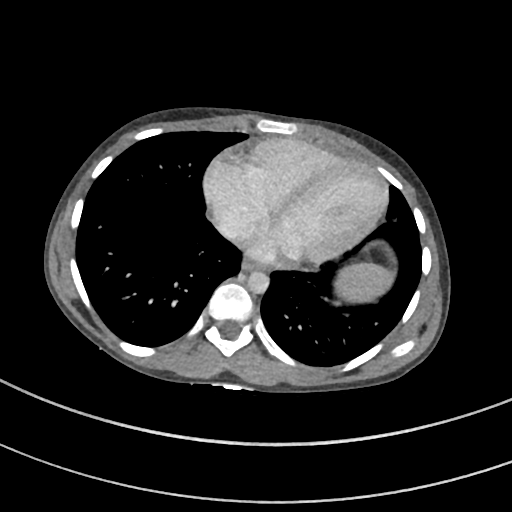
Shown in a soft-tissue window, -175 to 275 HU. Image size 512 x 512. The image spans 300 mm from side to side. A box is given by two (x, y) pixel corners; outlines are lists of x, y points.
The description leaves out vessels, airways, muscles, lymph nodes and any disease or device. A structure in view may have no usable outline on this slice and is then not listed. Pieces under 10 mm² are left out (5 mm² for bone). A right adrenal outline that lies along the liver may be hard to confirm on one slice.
Transverse CT slice, 9-year-old female, with contrast.
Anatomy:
- Right lung: outline (171, 132) (235, 132) (244, 136) (217, 152) (201, 176) (203, 215) (218, 234) (240, 252) (239, 270) (214, 287) (197, 318) (184, 333) (160, 345) (137, 345) (117, 335) (92, 304) (78, 268) (76, 239) (86, 197) (98, 177) (137, 142) with a hole (173, 297) (179, 301) (171, 308) (169, 303); 83.7 cm²
- Heart: outline (270, 134) (316, 144) (361, 162) (380, 174) (387, 189) (385, 208) (377, 222) (356, 243) (315, 263) (268, 263) (250, 256) (213, 224) (207, 214) (204, 191) (208, 166) (224, 150); 62.4 cm²
- Spinal canal: (220, 320)-(239, 337)
- Esophagus: (242, 258)-(261, 271)
- Left lung: outline (392, 187) (401, 193) (411, 211) (421, 248) (421, 273) (405, 310) (375, 344) (342, 363) (310, 365) (294, 358) (272, 338) (262, 319) (260, 307) (270, 287) (272, 273) (319, 274) (330, 268) (331, 276) (325, 292) (318, 297) (346, 318) (352, 314) (350, 309) (378, 304) (394, 287) (400, 271) (400, 260) (392, 244) (384, 237) (373, 236) (388, 221); 37.9 cm²
- Spleen: (334, 263)-(393, 302); 6.4 cm²
- Bones: outline (72, 260) (75, 262) (81, 283) (87, 296) (88, 306) (81, 298) (74, 283) (70, 267) (70, 262); (71, 199)-(82, 227); (92, 156)-(111, 177); outline (122, 342) (134, 346) (150, 348) (153, 350) (153, 353) (148, 356) (133, 355) (128, 353) (121, 347) (120, 344); (135, 128)-(161, 139); (190, 317)-(202, 334); outline (247, 325) (249, 326) (249, 332) (252, 335) (252, 338) (248, 343) (237, 349) (229, 356) (223, 354) (206, 337) (205, 334) (211, 327) (214, 326) (218, 331) (219, 336) (223, 340) (234, 341) (238, 338) (243, 328); (209, 284)-(251, 320); (224, 384)-(241, 388); outline (259, 319) (267, 334) (275, 344) (293, 361) (293, 365) (287, 364) (270, 353) (256, 330) (256, 324); (258, 120)-(295, 133); outline (380, 344) (380, 349) (368, 360) (351, 369) (344, 369) (347, 364) (352, 360); outline (379, 167) (384, 169) (394, 177) (401, 184) (401, 188) (397, 187) (389, 181) (380, 172) (378, 169); (393, 341)-(413, 356); (403, 291)-(419, 321); (414, 208)-(425, 232); (422, 247)-(431, 273)
- Skin surface: outline (191, 106) (248, 109) (342, 124) (380, 141) (411, 168) (437, 214) (450, 275) (445, 324) (436, 344) (421, 362) (397, 379) (360, 389) (310, 394) (263, 393) (255, 389) (253, 392) (233, 391) (210, 385) (165, 381) (135, 371) (106, 353) (72, 324) (53, 298) (44, 271) (46, 235) (62, 194) (87, 158) (119, 128) (152, 112)